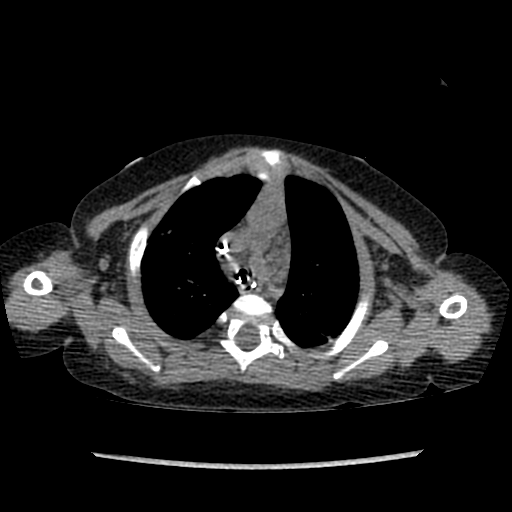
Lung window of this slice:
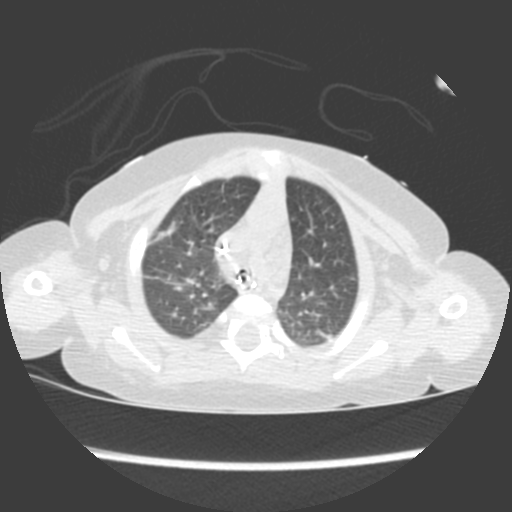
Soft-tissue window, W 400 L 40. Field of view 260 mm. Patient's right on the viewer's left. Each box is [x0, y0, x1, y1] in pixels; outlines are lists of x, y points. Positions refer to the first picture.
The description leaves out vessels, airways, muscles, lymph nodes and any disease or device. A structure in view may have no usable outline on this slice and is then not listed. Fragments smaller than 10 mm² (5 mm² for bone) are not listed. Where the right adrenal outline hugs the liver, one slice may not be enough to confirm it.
CT, axial slice, 2 y, female.
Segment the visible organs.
[{"structure": "spinal canal", "location": ["outline 249,323 251,323 258,331 259,341 254,347 249,349 242,349 236,345 234,338 238,331 243,326"]},
{"structure": "right lung", "location": ["outline 240,175 249,178 249,206 240,219 217,238 213,247 219,272 237,291 237,296 202,331 187,339 172,335 155,321 144,299 142,259 150,237 183,194 214,178"], "area": "29.2 cm²"},
{"structure": "left lung", "location": ["outline 289,175 316,182 332,193 347,220 358,263 358,295 347,324 338,335 315,347 304,348 293,342 275,315 276,303 284,292 290,266 291,242 284,192 284,183"], "area": "27.1 cm²"},
{"structure": "esophagus", "location": ["[245, 278, 262, 292]"]},
{"structure": "bones", "location": ["outline 34,271 43,272 49,279 51,283 50,291 45,294 35,295 30,294 25,290 25,279", "outline 117,327 124,329 127,338 134,348 144,359 150,362 153,366 158,366 159,368 157,370 152,369 130,348 125,344 119,342 113,336 112,332", "outline 142,230 145,230 146,232 145,246 139,260 139,264 132,270 130,267 130,251 134,238", "[184, 178, 199, 189]", "[221, 314, 225, 320]", "outline 233,319 241,320 243,322 232,338 234,344 243,352 250,352 261,343 259,327 261,325 265,325 268,327 267,335 270,341 273,344 277,344 282,347 283,356 280,357 278,352 275,354 269,351 259,357 256,357 248,363 244,369 242,369 241,364 226,350 221,343 222,341 230,339 228,336 228,329", "outline 248,295 254,295 261,298 270,307 270,311 261,314 249,314 235,306 234,304 237,300 243,296", "[259, 173, 267, 178]", "[263, 152, 278, 164]", "[272, 322, 289, 344]", "outline 364,302 366,303 365,313 350,341 342,349 331,354 330,352 334,348 336,341 347,327 360,304", "outline 378,340 382,340 387,343 387,348 383,352 364,359 353,367 344,371 339,377 334,377 334,374 344,370 366,354", "outline 454,295 460,295 466,300 466,309 458,317 448,318 441,314 439,309 445,300"]},
{"structure": "skin surface", "location": ["outline 217,134 279,137 351,154 372,165 423,203 438,218 451,245 489,265 509,291 495,344 480,375 460,388 431,390 412,399 379,405 345,405 319,411 280,413 191,411 130,403 80,382 55,355 29,355 22,351 1,301 1,241 28,228 65,219 93,188 142,156 175,142"]}]